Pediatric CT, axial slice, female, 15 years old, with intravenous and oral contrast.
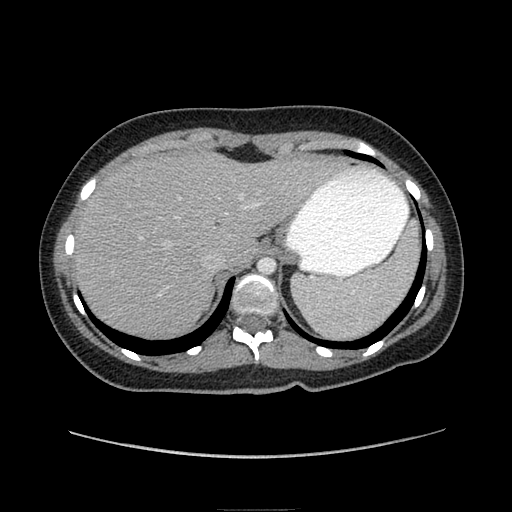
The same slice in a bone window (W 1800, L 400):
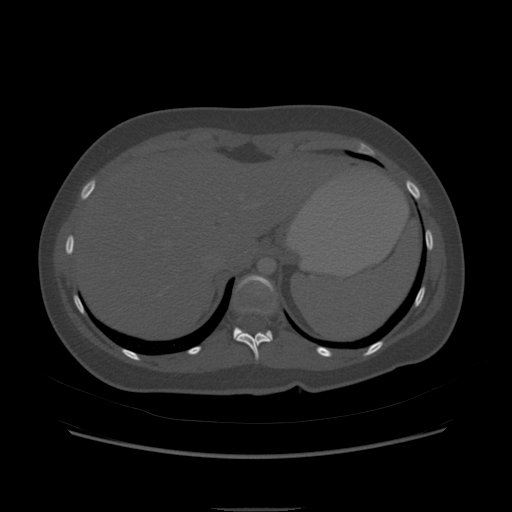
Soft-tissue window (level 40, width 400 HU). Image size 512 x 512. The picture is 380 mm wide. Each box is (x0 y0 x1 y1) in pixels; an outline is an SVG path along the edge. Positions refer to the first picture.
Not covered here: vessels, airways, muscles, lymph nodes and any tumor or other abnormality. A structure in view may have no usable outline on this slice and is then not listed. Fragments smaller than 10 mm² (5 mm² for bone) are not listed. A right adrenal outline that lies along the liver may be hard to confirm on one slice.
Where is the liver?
Outline M172 150H206L248 164L292 154L339 156L350 162L305 196L295 211L275 228L267 247L222 279L209 306L193 326L182 333L152 338L119 329L92 309L78 283L76 244L82 218L90 202L120 167L142 156Z; 170.4 cm².
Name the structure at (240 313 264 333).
Spinal canal.
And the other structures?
Right lung: outline M229 282L232 283L231 294L227 308L220 321L199 344L183 351L161 353L158 355L137 353L114 342L101 331L95 323V321H99L112 330L142 340L161 341L181 338L197 330L210 318L222 300L226 285Z; 11.1 cm²
Stomach: outline M359 164L373 166L389 174L407 198L409 215L397 241L380 261L349 275H324L300 269V257L286 246L295 216L318 188L340 172Z; 54.6 cm²
Spleen: outline M411 218L418 226L417 263L407 292L389 315L368 333L350 339H331L313 329L292 296V276L300 273L345 279L369 270L395 251Z; 40.2 cm²
Left lung: outline M422 259L424 260L425 264L423 270V277L421 279V284L415 294V298L411 306L408 311L380 339L364 347H358L355 349L345 347H328L320 343V341L353 342L366 336H369L382 326L408 295L416 278L418 267Z; 6.6 cm²
Bones: (65 235 74 254); (74 295 83 313); (81 180 95 199); (122 349 139 360); (188 346 200 354); outline M235 327L248 333L252 337L258 332L265 333L269 330L271 332L272 339L268 342L263 341L257 346L259 356L256 359L253 350L246 343L238 341L234 338L233 331Z; outline M252 275H257L265 278L271 284V290L266 285L260 282H255L254 280H249L240 285L246 278Z; (316 347 331 357); (358 143 374 154); (364 341 382 356); (406 180 420 198); (415 287 424 306); (426 230 433 249)
Skin surface: outline M297 105L349 108L381 120L416 149L439 180L457 222L463 253L461 303L446 340L424 359L361 381L319 391L300 387L265 394L132 391L111 385L91 373L66 347L50 320L42 295L38 262L46 217L76 163L108 131L151 112L178 108Z